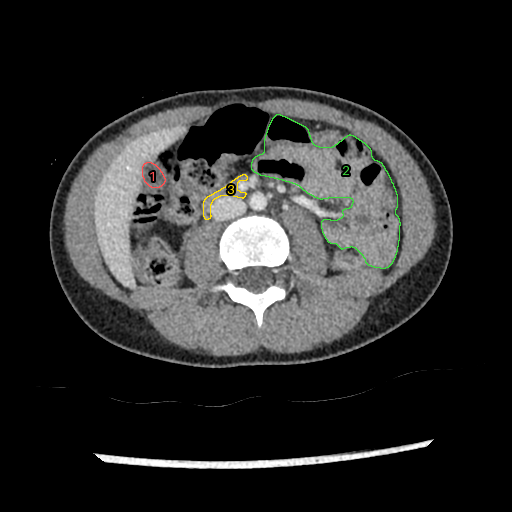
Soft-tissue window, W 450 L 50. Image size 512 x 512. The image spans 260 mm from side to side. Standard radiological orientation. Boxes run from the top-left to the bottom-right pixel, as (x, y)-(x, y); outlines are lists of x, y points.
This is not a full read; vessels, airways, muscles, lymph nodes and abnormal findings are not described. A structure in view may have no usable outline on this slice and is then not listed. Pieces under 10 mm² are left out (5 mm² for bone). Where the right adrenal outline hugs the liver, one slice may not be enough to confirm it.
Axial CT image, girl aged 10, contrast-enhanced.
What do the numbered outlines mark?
1: gallbladder
2: small bowel
3: duodenum
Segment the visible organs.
| Label | Position |
|---|---|
| Liver | outline (178, 125) (186, 125) (187, 129) (163, 149) (154, 161) (147, 159) (140, 165) (141, 184) (131, 207) (127, 227) (129, 259) (136, 284) (132, 289) (113, 275) (102, 258) (94, 217) (96, 190) (112, 160) (133, 139) (153, 130); area 14.3 cm² |
| Gallbladder | (142, 162)-(165, 187); area 1.2 cm² |
| Duodenum | outline (242, 174) (245, 174) (247, 176) (247, 179) (240, 180) (237, 183) (237, 189) (241, 192) (245, 192) (245, 196) (242, 198) (232, 195) (221, 195) (215, 198) (210, 205) (211, 216) (210, 218) (205, 219) (203, 216) (204, 199); area 1.6 cm² |
| Small bowel | outline (276, 114) (305, 126) (312, 142) (320, 147) (331, 147) (347, 135) (353, 135) (370, 148) (375, 160) (382, 163) (397, 194) (395, 213) (400, 222) (397, 251) (388, 267) (368, 265) (354, 247) (341, 249) (325, 238) (321, 221) (340, 218) (342, 210) (351, 206) (351, 198) (320, 199) (294, 183) (260, 175) (251, 169) (252, 159) (264, 151) (265, 135); area 28.7 cm² |
| Large bowel | outline (235, 102) (258, 106) (269, 114) (260, 145) (251, 155) (225, 167) (226, 182) (201, 200) (201, 214) (196, 223) (180, 225) (164, 220) (157, 224) (157, 231) (179, 260) (184, 277) (181, 283) (170, 287) (143, 285) (136, 277) (129, 242) (130, 220) (142, 186) (152, 190) (162, 188) (167, 178) (157, 161) (161, 152) (177, 143) (190, 127) (211, 111); (312, 130)-(341, 146); (331, 251)-(364, 271); area 31.0 cm² |
| Bone | outline (228, 283) (232, 284) (235, 287) (244, 288) (249, 292) (255, 294) (260, 294) (269, 287) (276, 286) (284, 290) (285, 295) (282, 299) (276, 300) (271, 303) (264, 310) (262, 315) (262, 323) (259, 326) (257, 324) (255, 314) (250, 307) (234, 301) (224, 289) (218, 288); outline (249, 216) (269, 218) (283, 230) (287, 237) (289, 251) (281, 264) (276, 266) (247, 265) (230, 270) (222, 260) (220, 257) (220, 240) (223, 233) (233, 222) |
| Body surface (skin) | outline (267, 86) (314, 90) (355, 102) (389, 120) (418, 146) (441, 181) (451, 214) (451, 250) (439, 285) (413, 316) (383, 337) (348, 353) (309, 363) (196, 367) (140, 355) (104, 339) (73, 308) (52, 261) (52, 206) (69, 164) (103, 127) (156, 100) (193, 91) |